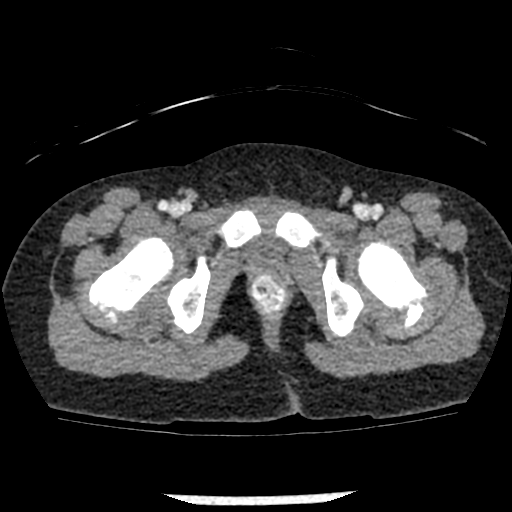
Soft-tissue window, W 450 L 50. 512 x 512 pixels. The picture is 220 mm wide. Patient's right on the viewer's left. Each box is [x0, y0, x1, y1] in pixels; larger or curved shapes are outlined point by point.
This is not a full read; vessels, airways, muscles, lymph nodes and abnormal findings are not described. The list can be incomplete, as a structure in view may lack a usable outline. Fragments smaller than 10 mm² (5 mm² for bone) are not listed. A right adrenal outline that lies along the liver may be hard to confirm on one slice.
Pediatric CT, axial slice, girl aged 3, IV and oral contrast given.
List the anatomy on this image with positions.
The right proximal femur is at outline 148,237 158,237 167,245 173,256 172,270 165,279 153,285 129,309 114,310 118,321 113,324 90,301 89,289 103,272 117,265 141,240. Urinary bladder at [246, 237, 284, 264]. Rectum: [248, 271, 287, 317]. Left proximal femur at outline 375,242 393,248 403,258 427,294 421,303 424,310 421,317 409,327 405,327 403,324 409,309 406,306 394,308 385,304 370,290 358,274 358,263 362,251. The other bones are at outline 200,257 205,259 205,264 209,270 209,283 201,322 194,330 187,333 174,322 174,316 168,304 168,296 172,288 180,280 190,278 195,273; [220, 210, 261, 247]; [276, 212, 318, 247]; outline 332,258 335,261 335,271 338,278 356,290 363,303 363,306 353,323 353,327 345,335 336,334 328,324 322,274 328,260. The outer skin contour is at outline 256,142 315,148 366,166 452,186 482,204 510,233 511,271 507,298 510,303 489,358 471,391 451,406 402,417 285,418 264,423 144,424 79,415 51,404 39,390 22,358 1,302 1,279 31,226 61,197 95,180 133,170 181,164 229,146.